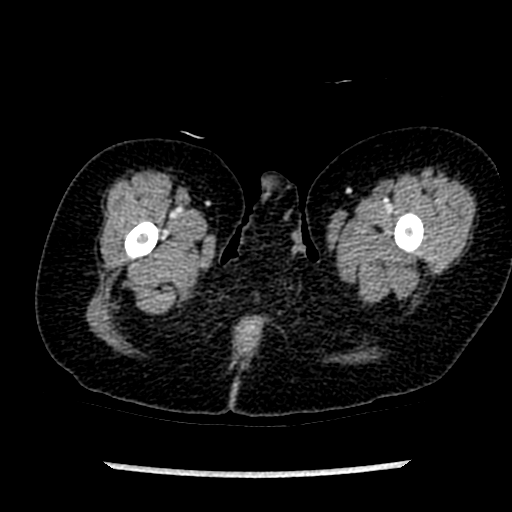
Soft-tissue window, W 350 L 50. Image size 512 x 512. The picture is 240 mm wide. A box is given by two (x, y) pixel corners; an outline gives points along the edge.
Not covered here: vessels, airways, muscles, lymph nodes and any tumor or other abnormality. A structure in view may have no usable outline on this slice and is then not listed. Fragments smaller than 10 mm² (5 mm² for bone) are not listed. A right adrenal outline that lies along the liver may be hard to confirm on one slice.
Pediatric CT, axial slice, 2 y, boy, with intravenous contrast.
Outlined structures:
| Organ or tissue | Where |
|---|---|
| Gonad | (262, 174)-(280, 191) |
| Bone | (125, 221)-(158, 257); (394, 214)-(423, 251) |
| Body surface (skin) | outline (409, 126) (446, 128) (476, 143) (491, 160) (510, 210) (510, 285) (458, 359) (433, 383) (403, 395) (330, 412) (273, 418) (188, 415) (141, 407) (91, 391) (61, 367) (47, 350) (35, 313) (35, 286) (42, 249) (67, 187) (79, 170) (102, 150) (138, 138) (185, 140) (217, 155) (250, 191) (260, 183) (260, 174) (268, 169) (281, 172) (283, 177) (298, 186) (305, 186) (353, 144) (381, 132) |